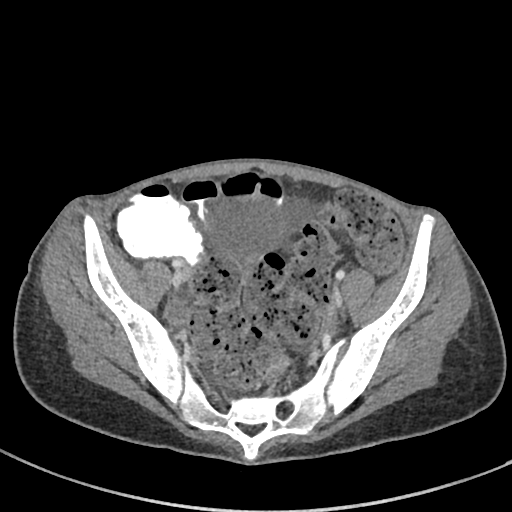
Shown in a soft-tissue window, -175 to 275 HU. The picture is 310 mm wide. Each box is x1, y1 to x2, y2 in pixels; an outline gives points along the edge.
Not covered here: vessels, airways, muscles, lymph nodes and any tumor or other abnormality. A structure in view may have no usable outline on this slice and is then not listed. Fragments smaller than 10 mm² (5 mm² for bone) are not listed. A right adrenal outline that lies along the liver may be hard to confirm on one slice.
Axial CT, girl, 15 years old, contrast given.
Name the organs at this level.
Small intestine, gonad (ovary), large intestine and urinary bladder.
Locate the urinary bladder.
Outline [244, 202, 263, 202, 273, 207, 279, 215, 282, 234, 279, 241, 265, 251, 247, 257, 237, 257, 227, 253, 216, 244, 211, 234, 211, 223, 221, 208].
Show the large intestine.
Outline [348, 188, 367, 192, 398, 216, 404, 237, 404, 252, 399, 266, 383, 274, 367, 270, 357, 260, 348, 233, 339, 228, 330, 229, 338, 245, 339, 260, 331, 273, 327, 312, 320, 335, 305, 347, 288, 348, 291, 364, 269, 387, 250, 392, 227, 388, 203, 364, 190, 338, 189, 325, 194, 311, 189, 290, 190, 272, 199, 262, 214, 254, 225, 254, 246, 262, 271, 250, 290, 246, 299, 237, 303, 224, 313, 218, 338, 190].
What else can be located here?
- Small intestine: outline [245, 171, 280, 177, 287, 189, 286, 207, 278, 210, 263, 199, 221, 205, 207, 226, 211, 250, 191, 267, 181, 257, 141, 260, 127, 253, 122, 246, 116, 234, 118, 209, 137, 189, 160, 181, 176, 190, 194, 178]
- Gonad (ovary): outline [172, 300, 179, 300, 183, 302, 187, 306, 189, 311, 186, 320, 179, 325, 171, 324, 166, 320, 163, 315, 164, 306]
- Bones: outline [87, 215, 96, 225, 107, 262, 120, 287, 158, 321, 179, 358, 181, 390, 175, 403, 144, 375, 123, 326, 90, 282, 84, 233]; outline [341, 340, 344, 341, 338, 348, 323, 387, 325, 411, 322, 416, 304, 434, 284, 433, 262, 442, 251, 459, 245, 456, 243, 446, 236, 439, 222, 431, 203, 430, 191, 424, 184, 414, 186, 405, 181, 400, 185, 387, 185, 366, 210, 406, 219, 414, 226, 415, 233, 401, 244, 398, 283, 398, 301, 388, 315, 376, 327, 352] with a hole [286, 398, 294, 404, 294, 410, 282, 421, 276, 417, 275, 407] with a hole [237, 421, 265, 423, 266, 426, 250, 437, 237, 428]; outline [426, 214, 433, 221, 424, 292, 416, 306, 388, 338, 363, 391, 335, 414, 334, 406, 328, 402, 328, 390, 336, 368, 346, 354, 353, 336, 383, 315, 400, 292, 408, 274, 420, 224]
- Skin surface: outline [223, 159, 275, 159, 305, 164, 357, 180, 400, 200, 439, 213, 479, 272, 497, 315, 507, 355, 507, 370, 496, 397, 472, 417, 433, 433, 349, 453, 268, 465, 241, 465, 128, 443, 77, 425, 41, 405, 25, 388, 16, 369, 13, 323, 18, 292, 30, 258, 53, 221, 67, 204, 81, 196, 112, 192, 150, 181, 178, 168]